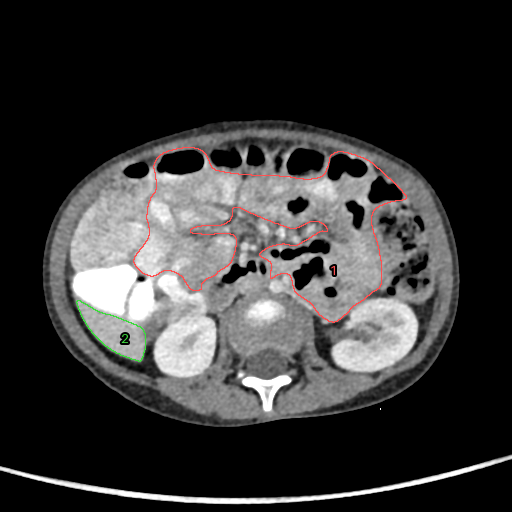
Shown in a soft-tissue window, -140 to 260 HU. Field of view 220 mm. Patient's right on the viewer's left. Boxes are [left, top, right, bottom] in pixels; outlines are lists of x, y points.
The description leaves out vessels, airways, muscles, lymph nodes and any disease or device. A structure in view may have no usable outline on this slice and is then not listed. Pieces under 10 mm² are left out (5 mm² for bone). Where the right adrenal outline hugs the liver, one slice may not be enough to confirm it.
Axial CT, 3 y, male, with contrast.
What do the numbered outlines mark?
1: small intestine
2: liver
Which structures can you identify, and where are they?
Liver: outline 77,300 80,300 100,312 116,316 140,326 145,333 145,349 141,360 138,361 120,355 105,346 86,325 78,309; 3.9 cm²
Duodenum: outline 250,258 258,258 268,264 267,279 264,280 252,275 243,277 235,284 234,298 229,305 219,312 211,312 206,302 203,285 233,264; 3.2 cm²
Small intestine: outline 182,147 202,150 216,170 239,174 316,178 325,172 330,155 337,151 355,154 372,162 406,195 405,199 380,205 371,216 381,260 379,288 337,321 328,321 294,291 288,274 270,278 271,264 259,255 272,245 296,245 319,231 326,231 326,227 318,221 310,221 289,228 239,207 232,209 230,220 224,224 202,225 190,230 202,234 230,233 236,238 231,262 207,278 201,289 190,289 180,275 170,270 153,276 142,273 133,259 149,234 147,206 156,188 153,165 163,152; 47.9 cm²
Large intestine: outline 138,160 150,165 154,186 145,206 147,234 132,255 131,264 150,278 164,272 176,275 190,292 201,292 207,311 172,319 151,343 142,324 100,309 76,296 70,288 75,274 70,262 70,246 80,219 105,184 121,169; outline 244,143 276,143 317,148 325,152 326,164 321,173 307,177 232,171 220,169 212,164 209,156 210,150; outline 396,202 409,202 418,209 432,249 433,292 428,299 417,304 387,295 383,291 383,262 373,218 378,209; 36.7 cm²
Right kidney: outline 189,316 207,316 214,322 215,343 211,361 203,371 192,376 168,375 162,372 156,364 153,351 154,344 161,332 170,323; 5.8 cm²
Left kidney: outline 373,298 391,298 409,306 418,321 415,340 404,356 386,367 369,372 345,369 334,361 331,349 335,344 347,339 363,343 372,339 352,321 351,312 362,302; 8.1 cm²
Bones: outline 279,375 287,375 290,378 290,381 277,389 271,401 271,409 269,411 266,411 263,408 263,401 259,392 253,387 244,385 242,380 248,376 253,376 263,380 270,380; [248, 301, 279, 320]
Skin surface: outline 250,118 281,118 314,124 377,146 412,165 437,194 456,245 459,270 457,308 446,341 433,363 400,393 374,405 339,414 234,428 204,427 163,417 129,401 87,370 58,336 44,298 43,254 53,218 74,186 107,160 151,140 209,122